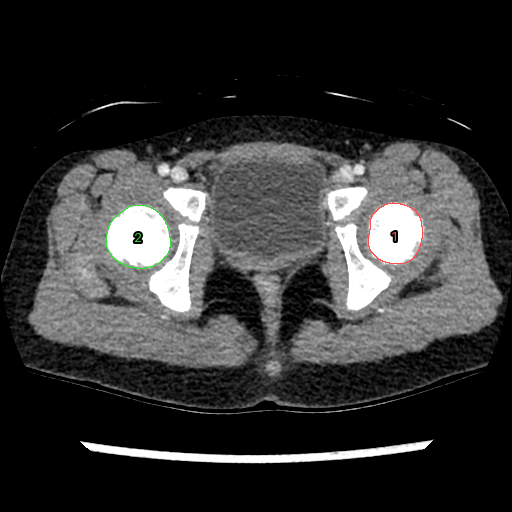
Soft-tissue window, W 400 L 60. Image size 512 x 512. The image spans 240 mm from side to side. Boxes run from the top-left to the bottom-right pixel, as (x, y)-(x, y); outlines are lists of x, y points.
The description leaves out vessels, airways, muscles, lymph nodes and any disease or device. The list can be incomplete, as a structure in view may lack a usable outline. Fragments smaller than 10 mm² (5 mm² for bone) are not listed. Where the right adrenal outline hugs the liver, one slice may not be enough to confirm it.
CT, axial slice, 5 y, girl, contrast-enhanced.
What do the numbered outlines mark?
1: left femoral head
2: right femoral head
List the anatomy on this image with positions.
Right femoral head: outline (131, 205) (146, 205) (155, 209) (167, 224) (170, 237) (169, 251) (159, 263) (153, 266) (136, 268) (124, 265) (115, 260) (106, 247) (106, 233) (111, 220)
Small intestine: (202, 161)-(219, 177)
Urinary bladder: outline (244, 157) (310, 160) (323, 166) (326, 182) (324, 245) (320, 251) (260, 262) (224, 253) (217, 248) (210, 225) (214, 177) (223, 164)
Rectum: outline (257, 272) (277, 273) (281, 277) (281, 285) (277, 297) (276, 306) (272, 312) (270, 312) (264, 306) (253, 281) (253, 276)
Left femoral head: outline (392, 202) (411, 207) (418, 213) (421, 220) (422, 238) (419, 249) (415, 256) (405, 263) (382, 261) (370, 251) (368, 246) (372, 214) (379, 207)
Other bones: outline (181, 224) (194, 225) (197, 227) (198, 232) (189, 263) (188, 288) (190, 305) (185, 311) (176, 311) (166, 306) (151, 290) (150, 278) (176, 253) (180, 239) (179, 226); outline (170, 188) (184, 188) (197, 190) (204, 194) (204, 207) (197, 221) (194, 222) (185, 215) (180, 213) (167, 200) (164, 194); outline (342, 188) (363, 188) (366, 191) (366, 193) (360, 203) (354, 209) (340, 219) (336, 219) (332, 215) (328, 205) (328, 195) (331, 192); outline (348, 224) (352, 224) (355, 227) (355, 237) (361, 254) (389, 277) (387, 286) (369, 303) (358, 309) (351, 309) (347, 305) (349, 284) (348, 267) (344, 250) (336, 232) (337, 228)
Outer skin contour: outline (246, 114) (312, 118) (440, 142) (465, 152) (481, 166) (510, 212) (511, 271) (510, 302) (493, 348) (480, 368) (386, 399) (335, 409) (259, 405) (212, 410) (171, 405) (97, 385) (54, 379) (38, 373) (27, 364) (1, 301) (1, 261) (24, 204) (44, 172) (74, 152) (131, 142) (211, 118)